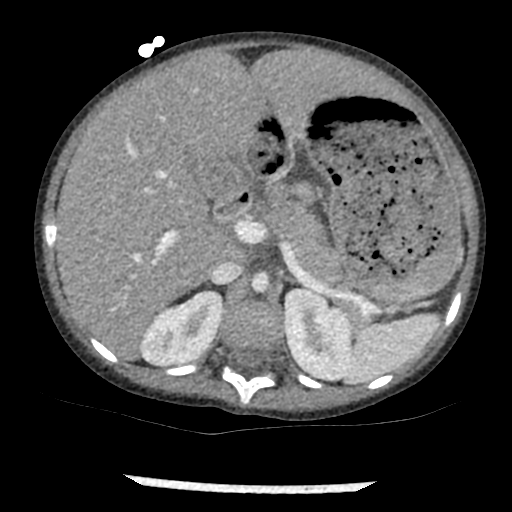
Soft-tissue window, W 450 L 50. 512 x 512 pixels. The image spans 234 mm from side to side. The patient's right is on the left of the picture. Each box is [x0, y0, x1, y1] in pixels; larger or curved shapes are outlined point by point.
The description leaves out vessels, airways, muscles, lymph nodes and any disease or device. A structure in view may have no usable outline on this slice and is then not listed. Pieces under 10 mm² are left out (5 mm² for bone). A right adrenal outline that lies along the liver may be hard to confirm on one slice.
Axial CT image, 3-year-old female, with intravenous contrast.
Outlined structures:
| Organ or tissue | Where |
|---|---|
| Liver | outline 285,49 322,52 348,60 395,85 415,105 380,91 335,91 314,100 305,108 298,121 297,139 277,109 266,109 240,132 236,158 207,157 202,160 196,168 195,178 207,202 211,220 217,226 229,226 247,251 249,261 229,259 219,263 205,281 152,314 137,339 139,359 128,361 119,357 78,320 64,295 58,272 58,203 66,172 82,136 96,115 117,96 140,80 189,57 224,51 248,68 260,57; [263, 182, 289, 205] |
| Right kidney | outline 201,291 216,291 222,296 222,313 218,329 202,354 193,361 178,365 157,366 146,361 140,353 139,343 151,320 163,309 181,304 |
| Stomach | [198, 159, 243, 199]; outline 269,111 276,112 283,121 291,139 293,158 290,166 283,174 274,179 263,181 252,176 245,168 240,158 239,144 248,126 259,116; outline 344,92 382,94 412,107 431,129 447,162 459,202 461,259 452,278 432,295 403,302 378,301 358,291 346,274 329,220 330,185 310,161 301,137 301,122 308,109 324,98 |
| Duodenum | outline 244,187 248,188 252,195 253,200 250,207 243,213 224,223 217,221 213,214 214,202 224,198 228,198 |
| Pancreas | outline 282,206 303,208 321,223 352,288 350,291 338,289 314,277 302,266 292,244 287,239 277,239 272,234 266,221 266,213; [332, 297, 361, 332] |
| Left adrenal gland | [282, 275, 297, 284] |
| Left kidney | outline 293,287 307,288 321,295 331,307 340,309 349,323 352,336 351,354 346,373 338,382 323,381 307,374 290,352 285,332 284,296 |
| Small intestine | [291, 180, 315, 206] |
| Spleen | outline 426,313 437,313 441,316 441,320 429,341 418,353 395,369 367,381 356,384 344,381 349,370 355,341 363,328 375,323 |
| Bones | [46, 225, 56, 245]; [92, 339, 116, 361]; [167, 365, 195, 375]; outline 226,367 230,371 242,376 247,382 255,377 267,376 273,382 273,384 270,386 258,388 245,403 242,401 242,398 235,386 223,378 224,369; [299, 375, 320, 388]; [368, 375, 391, 388]; [446, 294, 460, 324] |
| Skin surface | outline 247,31 289,32 327,38 363,49 394,65 426,93 449,121 473,163 483,195 485,250 481,280 473,308 459,336 441,361 420,380 373,405 338,417 307,421 253,417 168,403 124,390 97,374 70,348 50,315 38,279 34,251 38,191 50,155 76,114 109,83 154,53 195,38 |